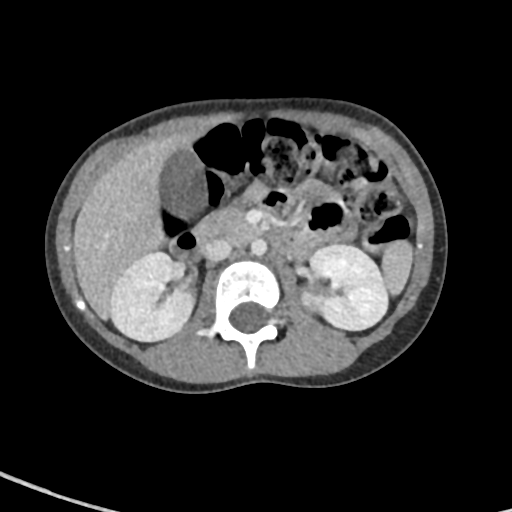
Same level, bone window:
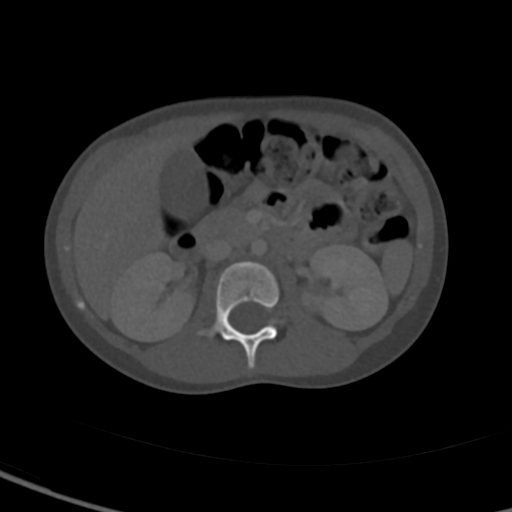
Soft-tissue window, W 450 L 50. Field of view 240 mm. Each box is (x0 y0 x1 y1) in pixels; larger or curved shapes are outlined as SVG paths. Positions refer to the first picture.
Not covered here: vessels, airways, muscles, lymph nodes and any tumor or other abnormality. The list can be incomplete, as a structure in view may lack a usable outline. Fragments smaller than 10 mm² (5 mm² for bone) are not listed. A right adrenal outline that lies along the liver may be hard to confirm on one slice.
Transverse CT slice, girl aged 5, contrast given.
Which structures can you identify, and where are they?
[{"structure": "vertebral canal", "location": ["outline M245 302H253L260 304L267 310L269 314V319L267 323L252 333H246L237 329L229 321L230 312L236 306Z"]},
{"structure": "liver", "location": ["outline M189 130L199 133L191 142L172 150L159 165L156 175L155 208L162 241L134 259L118 275L109 294L108 316L102 319L84 295L76 272L74 236L86 196L99 178L130 152L164 136Z"]},
{"structure": "gallbladder", "location": ["outline M179 149H187L195 155L201 165L204 176L205 191L203 200L196 212L189 217L178 215L169 210L158 193L160 170L165 161Z"]},
{"structure": "spleen", "location": ["outline M400 240L407 241L411 246V266L405 284L401 290L394 295L390 292L385 280L383 272V255L392 244Z"]},
{"structure": "pancreas", "location": ["outline M227 209H236L241 211L245 215L246 220L259 229L257 237L245 244L236 243L223 237L218 231L217 223L224 211Z"]},
{"structure": "duodenum", "location": ["outline M217 210H222V212L215 222L216 232L208 241L200 257L197 260L184 259L172 254L169 249V243L171 240L193 229L210 214Z", "outline M280 229L289 230L293 233V246L288 255L281 253L273 248L266 237L268 233Z"]},
{"structure": "small bowel", "location": ["outline M261 180L282 187L313 180L340 189L350 199L357 217L355 238L347 242L324 243L309 255L307 261L296 262L293 253L298 224L305 211L306 202L300 200L283 215L273 213L260 205L246 207L239 201L238 196L247 186Z"]},
{"structure": "large bowel", "location": ["outline M264 115L292 118L337 130L362 140L374 149L389 166L403 196L413 224L412 234L408 238L394 240L374 256L359 242L358 211L343 189L318 179H303L290 184L259 179L240 188L195 225L167 239L157 203L174 216L188 219L198 213L206 197V174L193 143L218 122Z"]},
{"structure": "right kidney", "location": ["outline M151 252L165 253L171 260L170 274L163 291H185L195 300L184 325L177 333L161 340L139 341L123 334L112 321L110 297L122 273Z"]},
{"structure": "left kidney", "location": ["outline M338 244L350 245L365 253L376 265L385 286L387 309L375 324L365 329L338 328L302 302V293L306 291L325 297L330 293V283L312 272L310 259L320 248Z"]},
{"structure": "bone", "location": ["outline M237 262L259 263L265 266L273 275L278 289L277 302L271 308L252 300L242 301L230 311L228 316L229 323L238 331L246 334L255 333L274 321L272 325L277 333L274 338L264 339L258 344L252 368L248 367L245 350L237 340H226L218 331L211 336L207 334L216 321V290L220 276L226 268Z"]},
{"structure": "body surface (skin)", "location": ["outline M286 96L333 98L369 108L392 122L423 159L439 192L447 233L443 284L424 328L401 354L383 367L354 381L327 387L257 383L208 393H182L148 385L116 369L95 354L71 329L56 303L48 279L44 248L46 223L66 174L79 156L103 134L152 110L209 98Z"]}]